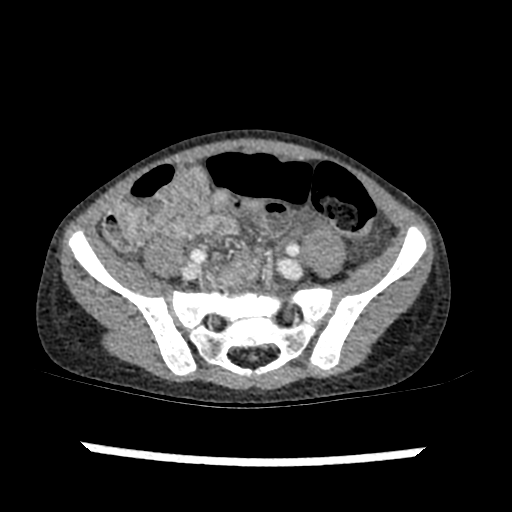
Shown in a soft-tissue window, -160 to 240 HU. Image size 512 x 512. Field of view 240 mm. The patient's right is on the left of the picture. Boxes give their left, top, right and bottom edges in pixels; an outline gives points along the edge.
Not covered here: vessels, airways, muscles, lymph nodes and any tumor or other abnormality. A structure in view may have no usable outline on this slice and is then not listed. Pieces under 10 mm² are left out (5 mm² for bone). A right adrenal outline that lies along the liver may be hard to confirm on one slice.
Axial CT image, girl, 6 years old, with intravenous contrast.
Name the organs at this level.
Small intestine and large intestine.
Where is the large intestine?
Outline (109, 210) (113, 210) (119, 217) (126, 236) (137, 249) (136, 252) (124, 253) (117, 251) (110, 245) (103, 236) (101, 232) (102, 218) (105, 213); outline (232, 149) (269, 152) (313, 163) (326, 158) (345, 166) (362, 181) (376, 204) (378, 214) (369, 233) (359, 238) (347, 237) (309, 209) (297, 212) (278, 199) (239, 197) (214, 187) (203, 159).
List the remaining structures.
Small intestine: outline (178, 161) (199, 162) (215, 189) (222, 189) (241, 199) (269, 199) (286, 204) (294, 213) (293, 223) (279, 237) (271, 237) (260, 230) (249, 216) (239, 216) (236, 218) (241, 229) (238, 236) (227, 234) (215, 240) (199, 238) (185, 241) (165, 235) (154, 237) (138, 248) (127, 235) (115, 207) (140, 174) (154, 166); left=204, top=243, right=265, bottom=291
Bones: outline (77, 232) (85, 237) (105, 270) (120, 285) (136, 294) (161, 298) (165, 302) (175, 328) (186, 343) (193, 359) (195, 367) (192, 371) (184, 374) (175, 373) (165, 362) (156, 338) (139, 308) (129, 299) (96, 279) (79, 262) (69, 244) (70, 238); outline (313, 288) (330, 291) (326, 312) (312, 323) (313, 332) (302, 354) (267, 371) (260, 370) (281, 353) (272, 342) (233, 345) (227, 350) (227, 358) (248, 373) (237, 373) (218, 364) (208, 365) (191, 339) (192, 330) (181, 322) (172, 304) (176, 292) (217, 293) (231, 298) (245, 294) (267, 296) (278, 302) (271, 321) (288, 330) (306, 321) (302, 308) (294, 300) (295, 294) with a hole (210, 312) (225, 315) (232, 321) (231, 325) (220, 334) (208, 331) (199, 322); outline (413, 227) (421, 233) (425, 241) (425, 248) (419, 258) (408, 271) (388, 284) (364, 306) (343, 341) (337, 362) (327, 369) (314, 364) (311, 360) (314, 348) (339, 303) (347, 296) (360, 294) (371, 289) (386, 276) (402, 248) (408, 230)
Skin surface: outline (248, 129) (284, 132) (316, 141) (393, 185) (429, 215) (445, 248) (450, 295) (443, 330) (427, 360) (406, 379) (382, 389) (265, 404) (212, 403) (158, 395) (83, 377) (54, 362) (40, 340) (36, 303) (46, 254) (64, 218) (102, 185) (178, 142) (215, 132)